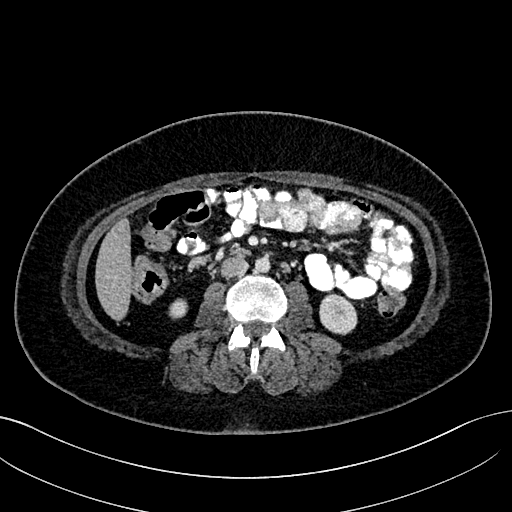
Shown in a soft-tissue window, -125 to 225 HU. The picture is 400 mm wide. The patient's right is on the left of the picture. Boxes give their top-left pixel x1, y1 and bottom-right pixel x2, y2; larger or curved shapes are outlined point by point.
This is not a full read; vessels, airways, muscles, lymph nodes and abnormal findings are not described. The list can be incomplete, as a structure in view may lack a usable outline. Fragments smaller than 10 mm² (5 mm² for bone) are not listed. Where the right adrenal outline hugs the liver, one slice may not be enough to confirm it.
Pediatric CT, axial slice, male aged 16, contrast given.
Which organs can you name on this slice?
Liver, large intestine, small intestine, right kidney, duodenum and left kidney.
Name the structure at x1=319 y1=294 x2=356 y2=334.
Left kidney.
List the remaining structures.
Liver: outline [124, 218, 129, 224, 130, 231, 130, 296, 125, 316, 121, 320, 116, 320, 105, 311, 98, 299, 95, 281, 96, 261, 104, 238, 111, 228]
Large intestine: x1=132 y1=254 x2=168 y2=304; x1=377 y1=288 x2=405 y2=319
Small intestine: outline [255, 182, 264, 183, 272, 192, 285, 189, 295, 198, 296, 190, 303, 187, 321, 194, 327, 202, 346, 201, 351, 196, 383, 209, 396, 222, 403, 224, 413, 237, 410, 285, 400, 290, 384, 287, 379, 280, 376, 293, 360, 299, 350, 298, 338, 287, 322, 291, 310, 285, 304, 266, 304, 258, 310, 253, 322, 253, 329, 263, 339, 263, 352, 277, 365, 272, 372, 234, 365, 218, 358, 230, 335, 235, 313, 226, 300, 232, 288, 232, 255, 224, 250, 232, 191, 256, 176, 250, 179, 234, 170, 249, 164, 252, 152, 251, 144, 245, 140, 230, 155, 202, 164, 194, 200, 187, 220, 190] with a hole [220, 196, 225, 199, 224, 211, 234, 219, 233, 224, 225, 233, 206, 241, 200, 237, 196, 227, 210, 217, 211, 204]
Right kidney: x1=168 y1=298 x2=187 y2=319
Duodenum: x1=232 y1=248 x2=250 y2=254
Skeleton: x1=226 y1=276 x2=286 y2=322; outline [238, 325, 241, 325, 243, 329, 243, 334, 249, 338, 249, 342, 245, 346, 234, 347, 230, 349, 228, 347, 231, 344, 229, 342, 230, 338, 234, 329]; x1=250 y1=348 x2=259 y2=372; outline [273, 327, 279, 334, 283, 343, 284, 349, 282, 350, 279, 348, 263, 346, 261, 344, 262, 337, 264, 335, 267, 335]
Outer skin contour: outline [243, 110, 310, 116, 372, 134, 422, 162, 453, 191, 475, 227, 491, 285, 491, 319, 487, 336, 479, 354, 464, 371, 446, 385, 408, 405, 340, 425, 271, 435, 194, 435, 142, 425, 93, 409, 54, 386, 34, 368, 16, 331, 14, 294, 26, 245, 54, 197, 87, 166, 153, 130, 197, 116]